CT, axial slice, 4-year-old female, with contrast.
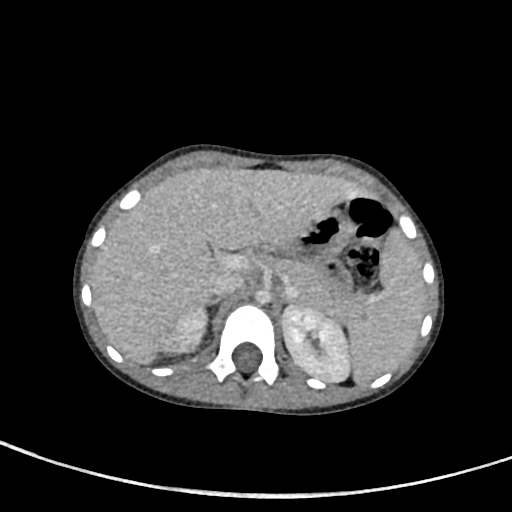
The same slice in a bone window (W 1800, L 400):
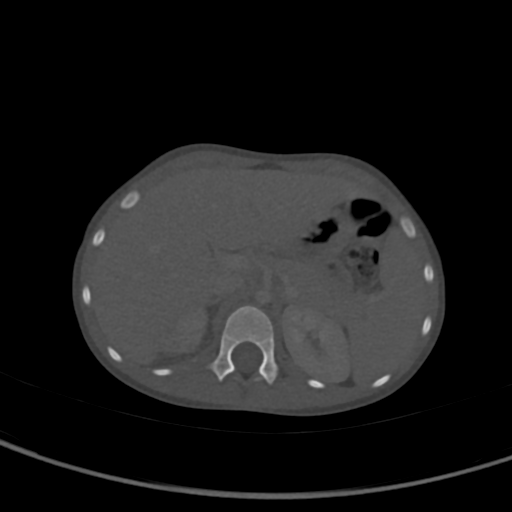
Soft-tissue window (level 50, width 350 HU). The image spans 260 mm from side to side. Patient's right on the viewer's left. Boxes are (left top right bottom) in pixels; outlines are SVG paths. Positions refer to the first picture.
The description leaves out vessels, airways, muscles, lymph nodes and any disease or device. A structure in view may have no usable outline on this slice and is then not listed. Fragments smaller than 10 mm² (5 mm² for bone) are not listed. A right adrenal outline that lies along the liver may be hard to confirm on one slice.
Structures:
[{"structure": "spinal canal", "location": ["(233 344 260 373)"]},
{"structure": "liver", "location": ["outline M208 169L332 176L374 190L379 198L355 195L340 200L316 213L304 228L278 244L222 249L219 252L220 273L211 283L212 296L201 307L185 311L168 325L151 362L137 363L123 356L101 328L92 296L96 262L117 219L134 207L150 188L172 176Z"], "area": "about 65.2 cm² on this slice"},
{"structure": "spleen", "location": ["outline M394 229L403 234L417 255L426 291L425 310L413 346L402 361L377 377L356 383L353 379L350 331L357 318L382 293V252L387 237Z"], "area": "about 18.1 cm² on this slice"},
{"structure": "stomach", "location": ["(274 210 348 261)"], "area": "about 6.2 cm² on this slice"},
{"structure": "pancreas", "location": ["outline M277 260H290L309 266L318 275L328 293L333 298L358 302L361 305L360 312L349 323L341 324L317 307L301 303L299 301L300 294L288 277L284 273H279L274 270V264Z"], "area": "about 5.7 cm² on this slice"},
{"structure": "small intestine", "location": ["(315 259 353 297)"], "area": "about 2.5 cm² on this slice"},
{"structure": "large intestine", "location": ["outline M359 197L370 198L382 204L393 220L380 250L379 288L375 293L369 295H363L356 290L352 275L340 257L350 238L346 206L351 199Z"], "area": "about 8.7 cm² on this slice"},
{"structure": "right adrenal gland", "location": ["(210 298 219 304)"]},
{"structure": "right kidney", "location": ["(162 310 207 355)"], "area": "about 3.6 cm² on this slice"},
{"structure": "left kidney", "location": ["outline M290 304L310 306L339 326L347 342L350 366L349 375L343 381H323L313 377L294 362L284 342L282 331V313Z"], "area": "about 10.2 cm² on this slice"},
{"structure": "skeleton", "location": ["(82 285 91 304)", "(92 228 105 245)", "(107 346 121 361)", "(120 191 139 208)", "(153 368 171 376)", "outline M242 306L257 308L266 315L271 323L274 342L273 356L277 366L275 378L271 383L261 378L258 372L263 354L260 348L251 341H242L234 347L231 352V360L235 368L220 381L209 366L220 351V342L227 319Z", "(308 379 324 388)", "(372 374 390 387)", "(400 217 415 237)", "(421 316 431 335)", "(423 264 433 282)"]},
{"structure": "outer skin contour", "location": ["outline M196 144L274 154L348 156L372 166L396 187L433 241L441 264L444 293L443 317L437 337L420 366L403 384L371 403L351 409L316 415H288L171 403L128 385L99 361L84 337L73 297L74 265L86 230L104 202L133 176L164 154Z"]}]